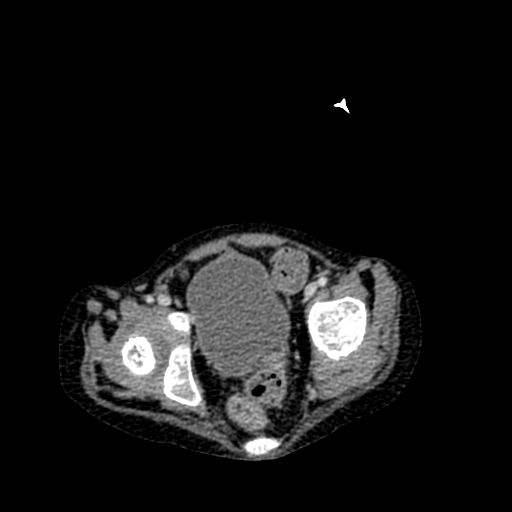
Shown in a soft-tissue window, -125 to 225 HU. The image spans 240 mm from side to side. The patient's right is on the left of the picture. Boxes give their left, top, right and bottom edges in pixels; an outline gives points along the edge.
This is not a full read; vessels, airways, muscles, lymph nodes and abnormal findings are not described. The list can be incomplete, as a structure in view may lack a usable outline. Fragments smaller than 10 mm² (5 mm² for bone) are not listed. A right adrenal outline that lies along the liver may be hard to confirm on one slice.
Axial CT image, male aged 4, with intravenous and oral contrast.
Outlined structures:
Right femoral head: left=122, top=337, right=155, bottom=374. Urinary bladder at outline (228, 252) (243, 254) (264, 266) (291, 328) (287, 353) (267, 351) (259, 359) (259, 369) (236, 377) (219, 375) (207, 362) (186, 298) (188, 284) (195, 273). Rectum at outline (264, 369) (277, 371) (283, 375) (286, 382) (286, 394) (278, 405) (265, 409) (269, 422) (260, 434) (252, 435) (227, 418) (224, 405) (231, 395) (243, 390) (242, 385) (248, 378). Large intestine: left=261, top=351, right=289, bottom=373; left=269, top=246, right=310, bottom=294. Other bones at left=164, top=346, right=200, bottom=405; left=168, top=313, right=188, bottom=331; left=246, top=438, right=277, bottom=453; outline (345, 297) (359, 300) (363, 304) (365, 324) (361, 340) (356, 348) (346, 355) (341, 355) (334, 359) (314, 343) (308, 320) (310, 310) (317, 302) (332, 302). Skin surface at outline (240, 222) (270, 223) (300, 230) (337, 248) (385, 260) (406, 276) (419, 305) (422, 333) (415, 367) (399, 394) (381, 409) (305, 447) (266, 460) (217, 457) (140, 439) (108, 426) (75, 403) (62, 385) (58, 365) (59, 329) (71, 299) (88, 286) (123, 282) (135, 276) (164, 250) (186, 236) (210, 227).